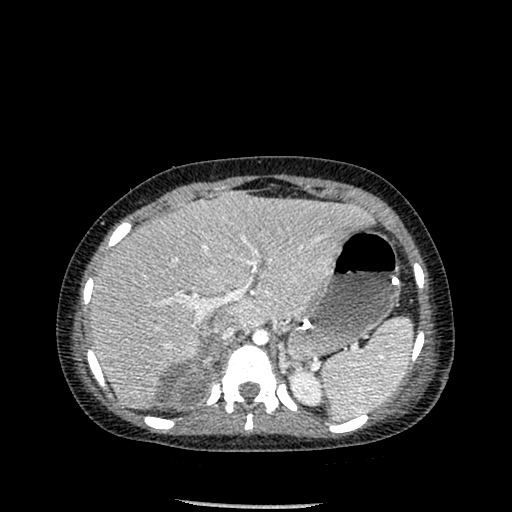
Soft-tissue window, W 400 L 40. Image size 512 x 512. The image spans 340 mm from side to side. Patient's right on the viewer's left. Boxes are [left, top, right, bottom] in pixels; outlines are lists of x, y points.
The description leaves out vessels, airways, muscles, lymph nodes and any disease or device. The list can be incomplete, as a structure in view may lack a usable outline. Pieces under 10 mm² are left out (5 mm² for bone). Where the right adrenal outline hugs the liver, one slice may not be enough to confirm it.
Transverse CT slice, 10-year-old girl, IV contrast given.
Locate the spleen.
Outline 394,317 409,319 413,328 410,356 400,382 373,409 348,419 331,420 329,400 320,376 322,365 335,354 362,348 385,321.
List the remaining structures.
Liver: outline 228,194 349,204 363,210 374,221 351,231 339,242 317,291 298,314 269,319 257,327 236,331 225,341 207,345 194,358 175,364 165,373 152,406 126,405 110,384 96,350 92,296 98,272 110,253 140,228 201,200
Right kidney: [173, 368, 216, 410]
Vertebral canal: [239, 381, 259, 399]
Left adrenal: outline 280,342 282,342 284,345 284,351 287,359 294,363 300,364 300,367 296,368 289,365 284,372 280,371 278,347 278,343
Stomach: outline 361,230 382,234 397,254 399,284 390,311 367,333 344,347 318,357 292,360 287,351 292,327 318,297 342,243
Left kidney: [290, 369, 322, 405]
Bone: [83, 279, 93, 303]; outline 89,351 93,352 100,366 104,380 103,384 101,384 98,381 90,367 87,358 87,354; outline 123,223 129,224 130,227 128,232 118,242 113,245 110,245 109,241 112,234 117,227; [145, 416, 173, 429]; outline 245,345 258,348 265,353 276,386 285,385 287,394 296,406 295,410 288,408 279,399 277,405 268,412 263,402 255,401 260,387 254,381 245,381 238,386 243,401 235,400 231,404 232,411 226,410 226,406 229,404 221,390 217,400 208,404 212,387 218,384 220,390 223,387 222,378 226,373 230,356; [244, 414, 252, 429]; outline 362,415 366,416 367,418 365,422 353,430 345,432 335,432 330,429 330,426 332,425 342,424; [412, 333, 424, 359]; [414, 264, 423, 287]
Body surface (skin): outline 245,156 308,156 360,166 394,186 425,225 447,277 455,343 449,375 439,398 409,428 372,443 334,449 194,451 110,433 96,424 74,398 58,357 56,312 66,268 88,229 124,194 164,170 192,162